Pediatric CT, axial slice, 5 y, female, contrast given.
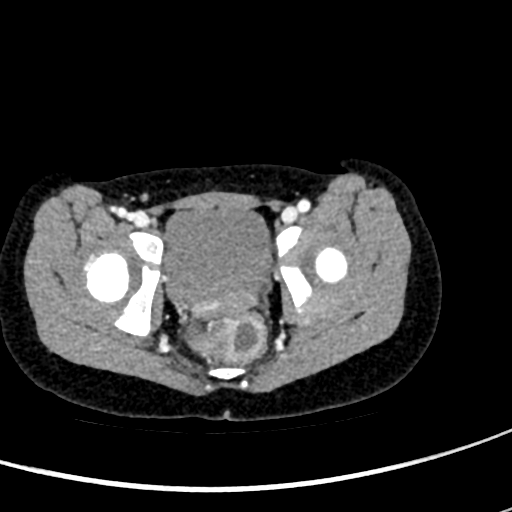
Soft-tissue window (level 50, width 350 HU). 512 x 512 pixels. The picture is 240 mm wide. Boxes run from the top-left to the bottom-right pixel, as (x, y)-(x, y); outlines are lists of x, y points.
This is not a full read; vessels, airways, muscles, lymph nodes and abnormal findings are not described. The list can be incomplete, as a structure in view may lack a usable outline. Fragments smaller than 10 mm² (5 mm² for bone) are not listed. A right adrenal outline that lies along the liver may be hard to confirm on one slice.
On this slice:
| Organ or tissue | Where |
|---|---|
| Right proximal femur | (84, 251)-(129, 302) |
| Urinary bladder | outline (210, 209) (249, 210) (262, 218) (270, 249) (267, 277) (263, 287) (245, 299) (229, 303) (181, 302) (168, 291) (165, 268) (167, 223) (177, 211) |
| Large intestine | outline (253, 298) (259, 299) (258, 304) (254, 307) (244, 311) (229, 313) (215, 317) (206, 323) (206, 327) (204, 330) (196, 333) (189, 340) (184, 339) (183, 335) (190, 323) (191, 318) (204, 316) (223, 306) (236, 304) |
| Rectum | outline (243, 313) (258, 315) (267, 328) (265, 348) (257, 360) (247, 365) (238, 366) (209, 356) (198, 355) (192, 351) (191, 341) (195, 336) (215, 329) (227, 316) |
| Uterus and cervix | (193, 303)-(219, 314) |
| Left proximal femur | (315, 247)-(347, 283) |
| Other bones | outline (144, 266) (147, 266) (150, 270) (157, 270) (159, 272) (159, 277) (151, 302) (149, 330) (145, 335) (137, 335) (120, 329) (115, 322) (124, 313) (124, 309) (131, 297) (140, 288) (142, 284) (142, 268); (130, 232)-(162, 264); (210, 368)-(243, 378); (277, 227)-(301, 256); outline (282, 266) (296, 267) (311, 288) (311, 293) (305, 299) (305, 301) (299, 306) (299, 309) (301, 310) (300, 311) (298, 311) (298, 308) (294, 304) (292, 295) (282, 276) (280, 269) |
| Skin surface | outline (351, 160) (380, 164) (407, 185) (431, 234) (441, 274) (441, 306) (433, 337) (413, 369) (383, 393) (337, 409) (266, 422) (124, 419) (80, 407) (42, 389) (26, 376) (1, 344) (1, 234) (22, 195) (37, 180) (53, 174) (107, 179) (164, 168) (247, 163) (328, 170) |